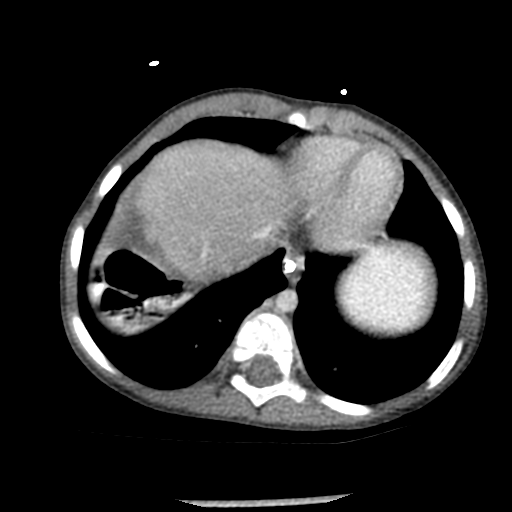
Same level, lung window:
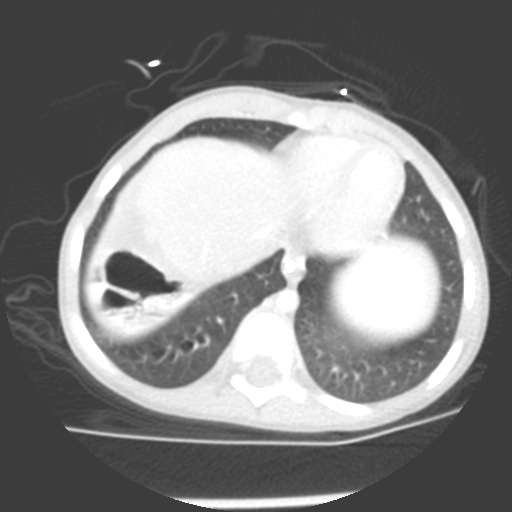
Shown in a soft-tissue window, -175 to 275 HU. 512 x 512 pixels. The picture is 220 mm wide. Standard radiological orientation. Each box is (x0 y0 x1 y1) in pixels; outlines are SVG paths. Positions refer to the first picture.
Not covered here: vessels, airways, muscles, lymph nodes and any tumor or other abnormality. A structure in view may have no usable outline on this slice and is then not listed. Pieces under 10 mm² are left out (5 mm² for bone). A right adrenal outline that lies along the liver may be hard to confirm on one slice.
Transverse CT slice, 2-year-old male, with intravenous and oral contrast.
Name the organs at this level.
Vertebral canal, right lung, left lung, heart, esophagus, liver, stomach and large bowel.
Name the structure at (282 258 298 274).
Esophagus.
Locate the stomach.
Outline M387 239L419 246L430 257L434 269L433 304L423 324L410 333L377 335L364 331L342 315L335 300L336 285L344 270L366 248Z.
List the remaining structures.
- Vertebral canal: (246 354 278 386)
- Right lung: outline M154 148L158 149L117 194L113 203V207L99 233L97 241L93 246L89 256L87 266L85 268L84 281L82 282L83 246L84 237L88 227L92 223L100 205L107 194L116 185L117 182L132 166Z; outline M279 250L283 254L280 267L286 285L265 297L243 316L213 366L187 385L153 387L126 374L100 348L83 319L82 293L94 320L106 336L116 340L137 338L168 321L208 288L249 270Z; (103 290 133 308); outline M121 251L130 252L144 260L158 270L168 282L174 281L178 283L179 288L170 293H158L142 298L138 293L111 284L107 280L105 266L107 260L114 253Z; (170 118 291 151)
- Left lung: outline M406 162L421 175L455 234L463 269L459 321L447 352L419 384L381 401L356 403L325 391L306 368L300 351V281L306 271L307 258L311 255L320 254L339 264L331 284V303L335 314L349 330L374 343L412 336L431 321L440 294L436 263L422 243L393 234L390 230L392 215L404 191Z
- Heart: outline M322 134L381 142L395 153L401 165V186L382 230L373 240L348 253L328 251L306 236L301 224V203L290 185L292 150L300 142Z
- Liver: outline M188 142L226 144L272 160L285 174L293 203L292 222L280 240L236 267L206 278L187 277L164 264L144 242L136 218L135 192L144 169L163 151Z
- Large bowel: outline M110 241L133 246L195 283L197 289L143 330L131 334L112 331L97 317L88 298L92 262L100 248Z
- Bone: (70 226 83 268); outline M75 316L80 320L112 371L101 366L82 345L74 330L72 323L73 318Z; (99 165 121 195); outline M262 313L273 314L280 318L290 332L292 360L288 379L305 391L304 398L299 402L288 395L280 394L255 405L231 382L233 377L238 375L250 386L263 388L280 383L284 379V374L278 363L269 354L256 353L244 360L234 359L237 336L243 325Z; (289 113 309 127); (321 396 369 415); outline M458 342L461 343V346L459 353L452 366L439 382L429 387L431 376L441 364L452 347Z; (442 199 463 235); (464 261 475 307)
- Body surface (skin): outline M225 88H253L363 108L412 138L451 185L479 246L486 285L485 320L479 343L465 368L422 406L390 421L361 429L316 432L262 429L179 415L146 405L99 378L74 350L64 323L61 269L66 237L77 213L112 160L154 120L190 98Z